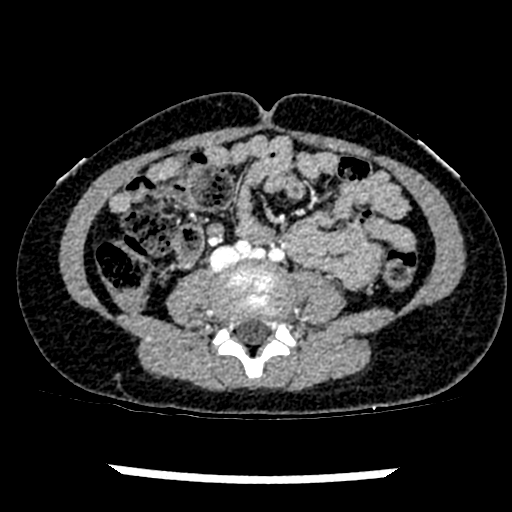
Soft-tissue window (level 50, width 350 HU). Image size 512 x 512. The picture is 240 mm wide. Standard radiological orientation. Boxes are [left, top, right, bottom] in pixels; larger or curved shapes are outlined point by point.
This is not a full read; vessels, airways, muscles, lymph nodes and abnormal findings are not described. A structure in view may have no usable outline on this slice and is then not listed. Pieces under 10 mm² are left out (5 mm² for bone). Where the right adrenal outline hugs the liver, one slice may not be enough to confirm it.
Axial CT, female aged 7, IV contrast given.
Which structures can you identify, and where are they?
The large intestine is at outline 124,234 133,236 152,255 153,259 151,276 145,289 145,305 140,312 135,314 123,311 114,302 100,277 93,255 93,247 98,241 111,240; [383, 247, 417, 290]; 10.2 cm². The small intestine is at outline 255,133 269,138 285,133 293,139 299,151 356,155 369,160 374,170 390,172 391,181 401,187 410,203 410,212 398,222 411,231 415,243 407,248 387,245 376,277 357,291 348,289 331,273 308,269 293,261 286,252 283,234 299,218 319,210 334,199 336,180 330,176 321,176 316,186 304,178 305,195 300,201 290,201 283,192 266,194 255,189 252,196 255,215 260,222 274,228 276,234 268,245 249,241 238,229 236,202 253,155 245,163 229,168 237,175 237,183 226,207 200,211 176,202 171,205 181,218 205,228 203,250 192,267 178,264 173,252 156,259 134,234 120,229 118,221 122,214 112,212 109,202 133,176 164,158 207,146 219,145 227,149 234,140 244,142; 56.3 cm². Bones at outline 281,325 287,329 294,340 294,343 289,348 287,354 275,355 268,358 263,364 260,375 257,377 250,377 247,374 242,362 237,357 220,353 214,341 218,333 222,330 225,330 230,338 242,348 245,354 253,359 257,358 265,347 275,338 276,330; [234, 274, 251, 283]; [249, 295, 265, 305]; [256, 276, 269, 289]. Skin surface at outline 217,92 237,92 265,103 293,94 316,94 350,102 381,116 419,140 458,174 489,217 510,273 510,292 497,332 479,362 459,382 421,401 354,413 225,417 102,397 73,384 47,361 25,323 16,282 20,245 34,212 54,184 84,158 170,106.